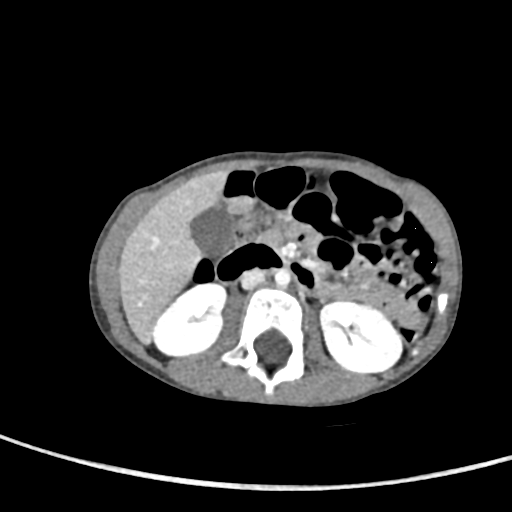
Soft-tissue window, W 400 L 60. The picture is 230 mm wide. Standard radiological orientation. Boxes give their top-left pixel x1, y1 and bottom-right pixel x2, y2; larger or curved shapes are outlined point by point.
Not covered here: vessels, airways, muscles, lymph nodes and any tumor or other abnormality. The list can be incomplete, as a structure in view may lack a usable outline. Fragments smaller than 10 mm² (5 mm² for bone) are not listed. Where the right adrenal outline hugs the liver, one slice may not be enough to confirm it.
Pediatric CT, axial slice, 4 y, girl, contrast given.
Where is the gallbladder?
Outline [212, 205, 218, 205, 225, 208, 231, 214, 234, 222, 232, 237, 225, 250, 217, 258, 210, 257, 201, 252, 190, 237, 188, 231, 189, 221].
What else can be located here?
- Liver: outline [213, 172, 224, 173, 217, 198, 192, 215, 185, 224, 197, 259, 187, 280, 158, 314, 151, 327, 150, 339, 144, 343, 133, 332, 122, 302, 119, 270, 124, 245, 137, 224, 157, 203, 189, 180]
- Right kidney: outline [201, 283, 218, 283, 226, 292, 225, 303, 221, 310, 223, 322, 216, 341, 208, 349, 191, 355, 171, 356, 163, 353, 154, 343, 153, 329, 156, 322, 177, 297]
- Large intestine: x1=191 y1=258 x2=214 y2=283; outline [286, 165, 299, 165, 311, 172, 317, 178, 316, 187, 299, 196, 282, 215, 268, 224, 257, 235, 233, 245, 237, 218, 248, 212, 256, 203, 254, 192, 256, 176, 265, 170]; outline [337, 167, 366, 176, 396, 193, 427, 228, 437, 247, 441, 266, 439, 293, 429, 312, 422, 313, 412, 299, 402, 296, 399, 285, 402, 274, 382, 248, 376, 242, 351, 232, 339, 219, 325, 183, 328, 173]; x1=397 y1=326 x2=421 y2=348
- Duodenum: outline [249, 240, 265, 242, 284, 257, 296, 260, 311, 269, 317, 276, 316, 289, 313, 292, 302, 290, 291, 272, 285, 267, 271, 270, 254, 268, 245, 271, 237, 282, 231, 285, 218, 281, 215, 272, 216, 262, 235, 247]
- Small intestine: outline [238, 167, 255, 168, 255, 174, 252, 181, 252, 192, 254, 201, 248, 209, 241, 213, 235, 213, 231, 211, 220, 202, 220, 197, 228, 171, 232, 168]; outline [314, 191, 323, 191, 329, 196, 337, 220, 348, 232, 377, 245, 400, 275, 397, 282, 399, 295, 411, 301, 421, 315, 428, 316, 423, 329, 396, 322, 367, 301, 345, 298, 318, 301, 314, 296, 320, 285, 321, 266, 293, 240, 286, 240, 278, 247, 259, 237, 300, 197]
- Left kidney: outline [338, 301, 367, 304, 380, 311, 390, 321, 402, 345, 398, 360, 390, 368, 375, 373, 357, 372, 341, 366, 332, 357, 324, 338, 320, 311, 325, 305]
- Bones: outline [264, 289, 285, 292, 293, 297, 301, 308, 303, 372, 296, 379, 281, 381, 274, 385, 269, 394, 266, 393, 266, 385, 257, 377, 251, 376, 246, 367, 239, 364, 232, 365, 222, 359, 224, 354, 233, 350, 240, 341, 251, 298, 256, 292] with a hole [271, 326, 279, 329, 289, 339, 293, 350, 286, 366, 268, 380, 256, 365, 257, 357, 252, 343, 258, 334]; x1=438 y1=294 x2=447 y2=312
- Skin surface: outline [239, 152, 342, 154, 414, 180, 437, 197, 451, 219, 459, 243, 461, 292, 449, 335, 418, 371, 389, 389, 336, 406, 292, 407, 222, 401, 187, 393, 157, 379, 130, 362, 108, 341, 92, 310, 89, 274, 94, 247, 110, 215, 124, 198, 143, 186, 200, 160]